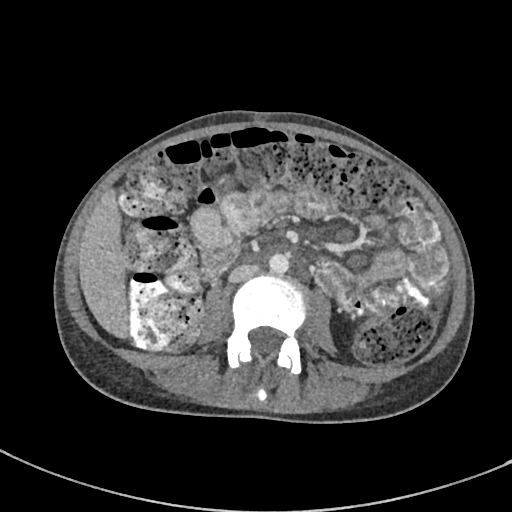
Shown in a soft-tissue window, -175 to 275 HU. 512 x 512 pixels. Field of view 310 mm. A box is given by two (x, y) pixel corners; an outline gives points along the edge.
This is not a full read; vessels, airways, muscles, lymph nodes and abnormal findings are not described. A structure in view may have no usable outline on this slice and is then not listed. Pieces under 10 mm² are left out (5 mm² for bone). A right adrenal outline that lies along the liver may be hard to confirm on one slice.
Pediatric CT, axial slice, 15-year-old girl, contrast given.
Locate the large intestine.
Outline (251, 125) (305, 132) (366, 153) (396, 168) (411, 183) (414, 191) (392, 213) (382, 207) (351, 212) (314, 189) (256, 189) (240, 183) (231, 170) (211, 177) (199, 187) (188, 211) (188, 233) (199, 259) (205, 289) (201, 338) (193, 348) (173, 354) (134, 346) (129, 338) (127, 282) (121, 260) (123, 212) (118, 204) (125, 172) (138, 159) (164, 146); outline (444, 294) (447, 294) (447, 298) (435, 333) (429, 343) (416, 355) (401, 363) (385, 367) (368, 366) (354, 355) (352, 340) (364, 322) (391, 312) (401, 305) (427, 308).
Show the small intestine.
Outline (228, 171) (238, 184) (246, 188) (290, 193) (314, 191) (338, 206) (339, 210) (324, 214) (316, 221) (294, 213) (275, 216) (240, 246) (237, 257) (223, 274) (209, 282) (200, 252) (192, 239) (190, 215) (202, 186); outline (411, 196) (423, 200) (441, 228) (451, 270) (449, 287) (427, 306) (401, 303) (371, 316) (349, 313) (319, 287) (314, 276) (316, 266) (323, 261) (334, 261) (361, 273) (375, 256) (391, 246) (365, 220) (365, 216) (392, 215) (402, 209).
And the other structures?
- Liver: outline (110, 189) (115, 192) (121, 216) (119, 260) (123, 273) (128, 328) (125, 337) (111, 333) (96, 319) (86, 300) (79, 271) (84, 228) (99, 199)
- Skeleton: outline (260, 276) (279, 278) (301, 294) (304, 318) (293, 333) (299, 349) (298, 373) (293, 373) (290, 366) (288, 368) (278, 364) (280, 348) (289, 336) (269, 325) (260, 325) (247, 333) (251, 358) (248, 361) (239, 358) (236, 367) (231, 367) (228, 361) (228, 339) (235, 327) (232, 310) (234, 297) (246, 282); (258, 390)-(266, 400)
- Outer skin contour: outline (231, 110) (296, 112) (345, 126) (406, 163) (444, 202) (457, 223) (469, 256) (473, 277) (473, 319) (461, 363) (443, 388) (430, 399) (391, 417) (350, 423) (297, 423) (254, 417) (186, 415) (143, 409) (112, 399) (94, 388) (72, 365) (56, 326) (53, 287) (58, 250) (76, 208) (113, 165) (142, 144) (194, 118)